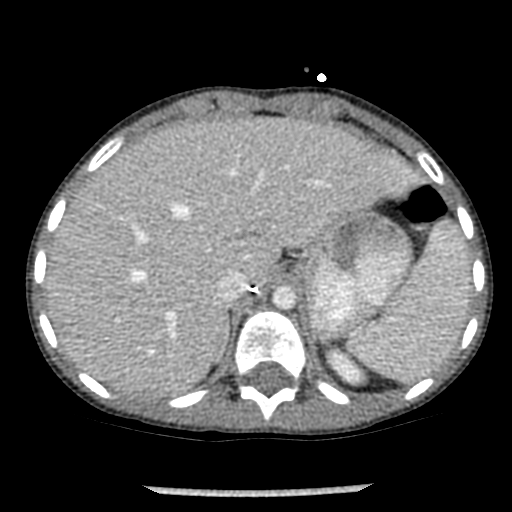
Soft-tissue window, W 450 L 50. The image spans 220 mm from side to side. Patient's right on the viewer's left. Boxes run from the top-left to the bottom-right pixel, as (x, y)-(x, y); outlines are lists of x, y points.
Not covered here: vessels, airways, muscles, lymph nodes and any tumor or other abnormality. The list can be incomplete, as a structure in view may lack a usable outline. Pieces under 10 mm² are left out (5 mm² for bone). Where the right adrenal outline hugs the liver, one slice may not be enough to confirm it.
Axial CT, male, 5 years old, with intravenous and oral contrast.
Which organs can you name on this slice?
Spinal canal, liver, spleen, stomach, large intestine and left kidney.
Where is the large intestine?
Outline (426, 184) (435, 185) (441, 190) (451, 209) (451, 215) (442, 217) (431, 225) (421, 253) (417, 257) (414, 236) (410, 227) (398, 218) (377, 211) (374, 208) (395, 201) (409, 190).
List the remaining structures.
- Spinal canal: outline (269, 364) (277, 365) (283, 368) (287, 373) (287, 380) (285, 384) (278, 389) (271, 392) (266, 392) (259, 389) (254, 384) (251, 377) (251, 373) (253, 370)
- Liver: outline (218, 117) (293, 119) (343, 130) (397, 155) (420, 175) (423, 182) (398, 195) (377, 199) (363, 209) (348, 209) (337, 214) (304, 247) (282, 245) (278, 255) (225, 307) (218, 348) (195, 383) (179, 391) (160, 394) (114, 388) (76, 364) (56, 335) (48, 306) (49, 263) (56, 232) (85, 184) (147, 134) (181, 120)
- Spleen: outline (444, 220) (455, 222) (465, 241) (469, 268) (465, 314) (443, 360) (420, 379) (400, 380) (366, 364) (349, 348) (348, 339) (355, 328) (382, 317) (395, 303) (415, 271) (434, 228)
- Stomach: outline (363, 212) (383, 214) (404, 229) (412, 249) (411, 263) (402, 283) (374, 316) (363, 320) (341, 338) (320, 342) (314, 334) (307, 304) (309, 259) (329, 228)
- Left kidney: outline (327, 347) (341, 349) (353, 358) (361, 366) (366, 376) (366, 381) (360, 383) (353, 383) (340, 377) (325, 363) (322, 358) (323, 352)
- Bones: (34, 250)-(46, 282); (39, 314)-(57, 347); (48, 199)-(65, 231); (79, 373)-(109, 397); (88, 138)-(121, 171); (170, 390)-(206, 407); outline (266, 311) (276, 312) (287, 318) (299, 336) (305, 359) (297, 377) (279, 362) (271, 359) (259, 361) (242, 373) (238, 369) (236, 352) (241, 332) (252, 316); outline (242, 386) (251, 386) (267, 398) (270, 398) (284, 388) (296, 388) (296, 390) (294, 392) (293, 399) (281, 401) (275, 407) (270, 416) (266, 419) (259, 405) (254, 400) (249, 398) (245, 399) (241, 396); (318, 382)-(348, 404); (405, 378)-(432, 399); (415, 149)-(443, 183); (458, 207)-(473, 238); (462, 318)-(477, 347); (473, 260)-(484, 290)
- Skin surface: outline (306, 84) (339, 88) (397, 117) (433, 148) (469, 197) (487, 241) (493, 284) (487, 327) (469, 363) (444, 390) (413, 411) (363, 429) (329, 435) (179, 431) (116, 417) (84, 401) (58, 377) (43, 356) (30, 324) (26, 302) (30, 244) (38, 221) (59, 184) (108, 130) (157, 100) (212, 86) (277, 88)